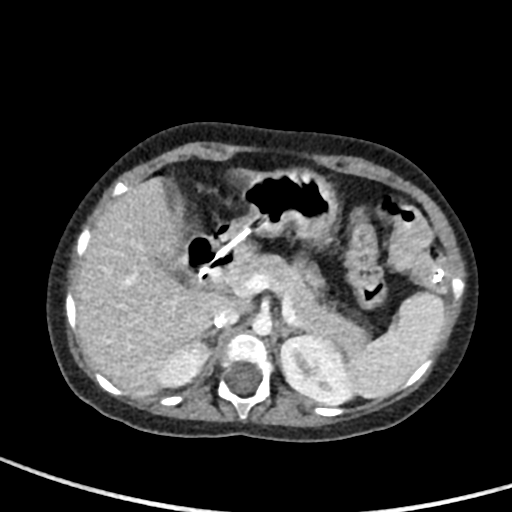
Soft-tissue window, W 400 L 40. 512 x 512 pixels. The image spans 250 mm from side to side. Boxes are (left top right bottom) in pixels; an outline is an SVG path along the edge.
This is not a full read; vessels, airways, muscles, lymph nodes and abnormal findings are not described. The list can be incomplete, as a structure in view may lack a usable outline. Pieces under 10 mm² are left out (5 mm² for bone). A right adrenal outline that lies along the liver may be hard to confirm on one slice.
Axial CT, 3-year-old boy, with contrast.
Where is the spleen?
Outline M419 292L433 294L443 303V325L433 349L392 393L383 397L359 394L350 382L349 359L382 336L403 302Z.
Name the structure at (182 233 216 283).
Duodenum.
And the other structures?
- Spinal canal: (226 363 259 394)
- Liver: outline M159 177L164 184L166 206L182 231L180 266L183 273L208 292L251 302L254 310L240 314L236 309L227 307L213 317L196 340L166 354L155 374L158 399L141 405L87 362L77 331L76 283L90 241V231L102 211L141 184Z; (233 168 256 178)
- Stomach: outline M290 167L305 168L329 182L337 201L335 223L326 234L315 238H301L294 231H285L280 237H260V250L236 257L223 268L220 281L213 283L211 278L217 262V250L212 234L216 226L250 210L243 202L242 194L260 172Z
- Pancreas: outline M264 254L282 258L287 267L305 283L318 305L363 329L367 334L365 345L358 351H342L333 340L305 331L292 302L275 292L262 273H255L238 284L222 281L225 267L235 259Z
- Small intestine: outline M298 250H305L309 252L317 262L323 274L326 285V296L322 301L316 300L308 284L290 266L291 257Z; outline M383 192L406 198L430 224L448 263L450 289L447 295L422 287L403 273H391L388 270V243L374 207L378 196Z
- Large intestine: (166 177 187 225); outline M362 203L367 207L375 229L388 291L385 305L372 312L362 310L356 303L347 280L344 263L345 240L350 216L353 208Z
- Right adrenal gland: (202 328 218 341)
- Right kidney: (157 342 209 387)
- Left kidney: outline M300 335L326 338L337 346L352 392L349 400L337 405H329L313 400L291 387L282 365L281 347L287 340Z
- Bones: (67 296 75 326); (78 230 89 253); (97 375 120 394); (114 183 127 194); (162 396 181 405); outline M242 334L252 336L262 343L265 350V360L270 365L268 375L269 393L262 400L249 407L245 418H241L238 414L237 407L229 399L222 397L219 393L220 383L223 382L228 390L238 398H251L256 394L262 382L264 375L263 371L256 361H252L249 358H230L228 353L231 348L229 344L233 339Z; (316 408 341 416); outline M428 361L429 364L424 372L415 381L407 385L406 384L411 376L424 363Z; (452 279 462 296)
- Skin surface: outline M192 122H227L367 140L410 160L439 189L459 218L473 248L478 272V305L471 338L459 365L443 387L418 410L390 427L332 441L287 442L242 436L184 438L149 433L116 421L88 405L70 388L56 361L46 321L48 273L60 236L81 199L116 160L146 138L167 128Z